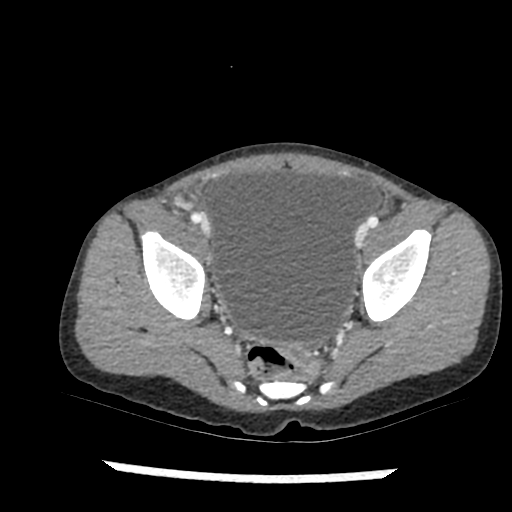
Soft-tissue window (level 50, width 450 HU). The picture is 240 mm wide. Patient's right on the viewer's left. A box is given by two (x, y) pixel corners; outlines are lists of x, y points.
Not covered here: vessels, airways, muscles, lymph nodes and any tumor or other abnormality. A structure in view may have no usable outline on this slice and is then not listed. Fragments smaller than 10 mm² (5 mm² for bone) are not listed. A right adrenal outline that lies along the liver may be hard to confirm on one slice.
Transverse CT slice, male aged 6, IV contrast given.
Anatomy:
Urinary bladder: outline (270, 168) (358, 176) (372, 181) (381, 191) (380, 204) (360, 224) (355, 234) (357, 275) (351, 312) (340, 333) (323, 349) (307, 350) (273, 344) (241, 334) (227, 318) (214, 288) (210, 264) (210, 223) (198, 196) (198, 187) (209, 178) (225, 172); 55.4 cm². The rectum is at outline (252, 342) (260, 342) (274, 347) (290, 348) (311, 358) (321, 360) (323, 364) (317, 380) (314, 382) (292, 380) (261, 381) (253, 378) (245, 366) (245, 351) (247, 346); 5.3 cm². Bones at outline (148, 231) (157, 232) (163, 239) (196, 259) (202, 267) (204, 287) (200, 308) (194, 317) (183, 319) (175, 316) (152, 293) (143, 263) (142, 236); (234, 382)-(244, 392); (257, 397)-(266, 405); outline (275, 381) (303, 384) (305, 387) (299, 393) (290, 397) (272, 398) (266, 395) (260, 389) (260, 386) (264, 383) (272, 383); (297, 396)-(310, 404); (321, 382)-(332, 393); outline (418, 229) (424, 229) (431, 236) (427, 261) (419, 285) (410, 300) (392, 316) (385, 320) (374, 321) (368, 315) (363, 300) (363, 275) (376, 258). Skin surface: outline (266, 142) (314, 144) (365, 159) (456, 204) (482, 225) (495, 246) (500, 263) (501, 314) (491, 353) (474, 378) (434, 401) (364, 425) (333, 431) (291, 427) (270, 435) (250, 435) (155, 411) (100, 391) (71, 372) (60, 348) (60, 316) (78, 253) (95, 223) (127, 196) (206, 158) (233, 148).